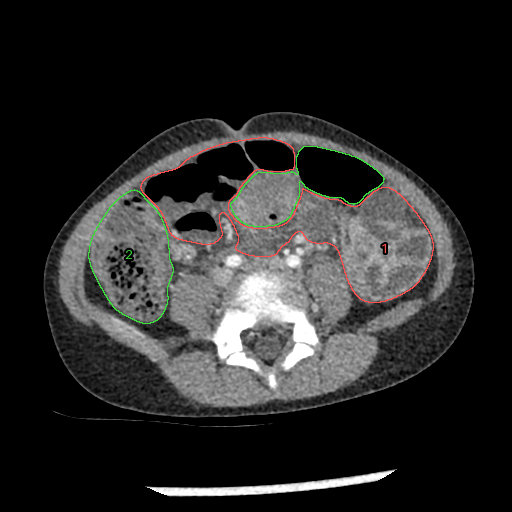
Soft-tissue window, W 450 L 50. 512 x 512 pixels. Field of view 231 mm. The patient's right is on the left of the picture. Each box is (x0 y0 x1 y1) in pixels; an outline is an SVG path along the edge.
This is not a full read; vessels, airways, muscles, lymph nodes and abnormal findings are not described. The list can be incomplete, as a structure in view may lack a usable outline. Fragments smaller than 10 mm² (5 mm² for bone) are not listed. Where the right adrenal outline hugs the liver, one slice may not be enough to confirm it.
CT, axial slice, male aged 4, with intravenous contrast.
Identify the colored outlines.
1: small intestine
2: large intestine
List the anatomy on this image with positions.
The large intestine is at outline M134 189L161 216L173 267L165 309L157 320L150 323L136 321L112 306L88 258L90 241L99 222L120 196Z; outline M303 146H317L355 156L376 169L383 176V182L353 204L340 197L316 193L300 181L299 196L286 220L267 226L241 222L234 215L230 203L244 184L257 172L292 171L297 174L296 156Z. Small intestine at outline M258 137L289 144L294 152V167L285 171L255 170L228 203V209L237 221L253 228L285 223L294 213L302 188L356 206L378 188L389 187L413 208L432 238L431 259L419 281L391 299L364 301L348 283L339 253L333 245L311 242L298 231L274 255H248L236 250L238 236L223 212L219 215L222 235L214 243L201 244L171 235L161 212L142 192V181L153 174L178 167L190 156L207 148Z. Bones: outline M262 273L269 280L274 276L277 278L278 284L282 287L275 295L283 304L304 313L317 338L314 345H308L313 353L301 358L287 369L282 364L296 343L293 339L295 325L293 322L263 315L252 326L239 333L241 350L247 358L256 363L258 371L242 365L228 364L226 357H220L218 346L213 339L228 310L243 312L246 310L242 306L243 303L236 299L239 297L238 292L244 280L254 274L260 276Z; (268 374 275 385). The skin surface is at outline M276 112L312 116L354 134L413 171L447 204L463 229L473 263L471 302L459 333L433 363L409 379L374 393L321 407L263 416L190 418L139 413L99 399L85 389L66 367L48 321L44 271L48 254L61 228L118 166L161 132L191 120L211 119L241 124Z.